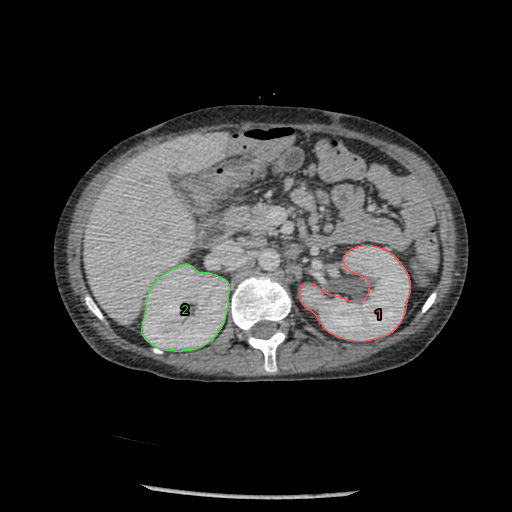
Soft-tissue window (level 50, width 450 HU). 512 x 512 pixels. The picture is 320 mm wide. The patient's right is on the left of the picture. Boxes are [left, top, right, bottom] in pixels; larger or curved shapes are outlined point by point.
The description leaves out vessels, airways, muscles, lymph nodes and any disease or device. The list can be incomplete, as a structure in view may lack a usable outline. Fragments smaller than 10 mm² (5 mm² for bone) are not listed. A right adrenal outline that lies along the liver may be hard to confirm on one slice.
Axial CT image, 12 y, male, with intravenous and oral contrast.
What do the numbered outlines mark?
1: left kidney
2: right kidney
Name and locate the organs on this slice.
- Liver: outline 206,133 227,135 222,156 203,169 173,172 167,177 174,194 195,222 193,245 184,258 153,279 133,321 128,325 121,324 102,308 86,277 83,242 90,216 107,183 134,157 174,138
- Right kidney: outline 183,264 189,264 199,272 215,274 228,282 225,319 217,334 200,347 182,351 161,349 147,341 141,332 146,299 160,276
- Small intestine: outline 293,139 297,140 296,144 305,152 303,161 296,170 287,173 277,163 269,164 261,180 236,189 203,218 197,217 191,211 172,183 174,175 208,170 229,158 243,154 252,156 262,154; outline 372,162 385,166 397,177 411,174 418,176 433,205 436,222 419,232 403,250 373,240 353,244 335,243 324,247 307,243 305,240 311,235 329,235 334,230 338,212 332,202 331,191 338,183 363,188 363,204 368,215 388,218 404,228 399,209 381,199 368,178
- Duodenum: [200, 209, 229, 248]
- Pancreas: [223, 202, 269, 235]
- Large intestine: [225, 126, 297, 156]; [314, 137, 367, 182]; [410, 226, 440, 288]
- Spinal canal: [253, 319, 276, 339]
- Left kidney: outline 363,245 376,246 392,253 409,276 410,292 403,318 392,332 375,339 354,341 328,332 302,304 299,291 302,284 310,283 328,294 361,301 368,293 368,281 347,269 343,258 350,249
- Bones: [86, 297, 102, 318]; [154, 349, 161, 354]; [231, 278, 290, 329]; outline 278,332 281,332 284,335 284,338 275,348 275,369 273,371 268,371 265,368 266,360 264,353 260,349 255,348 249,342 249,339 252,337 256,339 267,340; [422, 293, 435, 311]
- Skin surface: outline 231,104 298,106 365,118 413,141 441,169 457,197 465,221 467,268 461,293 449,318 414,358 385,371 340,379 193,381 162,377 114,363 96,352 81,335 62,301 54,271 56,228 70,194 97,160 127,138 191,111